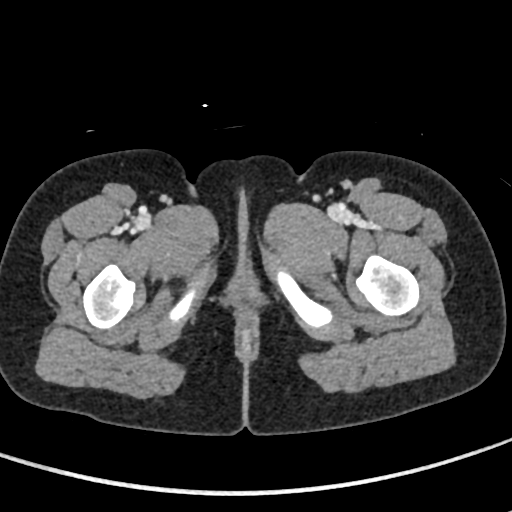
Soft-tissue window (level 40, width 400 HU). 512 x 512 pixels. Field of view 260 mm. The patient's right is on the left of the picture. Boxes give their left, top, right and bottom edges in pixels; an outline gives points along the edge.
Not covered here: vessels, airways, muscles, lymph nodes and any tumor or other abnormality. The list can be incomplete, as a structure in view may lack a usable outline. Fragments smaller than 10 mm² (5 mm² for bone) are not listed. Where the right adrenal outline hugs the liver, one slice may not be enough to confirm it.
Axial CT image, 5 y, girl, with contrast.
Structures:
- Right proximal femur: outline (111, 264) (116, 265) (123, 275) (134, 284) (135, 288) (130, 308) (114, 325) (103, 329) (96, 327) (88, 319) (84, 309) (83, 294) (88, 284) (106, 266)
- Left proximal femur: outline (373, 255) (411, 272) (418, 287) (418, 302) (414, 307) (398, 315) (389, 315) (380, 311) (366, 298) (358, 287) (356, 279) (363, 272) (367, 259)
- Other bones: left=172, top=296, right=190, bottom=318; outline (281, 274) (286, 274) (289, 276) (307, 297) (324, 307) (329, 312) (330, 318) (326, 323) (322, 325) (312, 325) (306, 322) (298, 314) (280, 286) (278, 279)
- Outer skin contour: outline (131, 149) (164, 152) (191, 171) (219, 160) (253, 155) (274, 156) (295, 166) (305, 166) (325, 154) (351, 150) (400, 156) (431, 168) (466, 199) (479, 219) (497, 260) (509, 321) (505, 343) (495, 367) (478, 386) (453, 399) (376, 423) (303, 435) (239, 434) (218, 438) (171, 435) (116, 427) (79, 415) (33, 407) (1, 381) (1, 246) (27, 199) (50, 175) (83, 158)